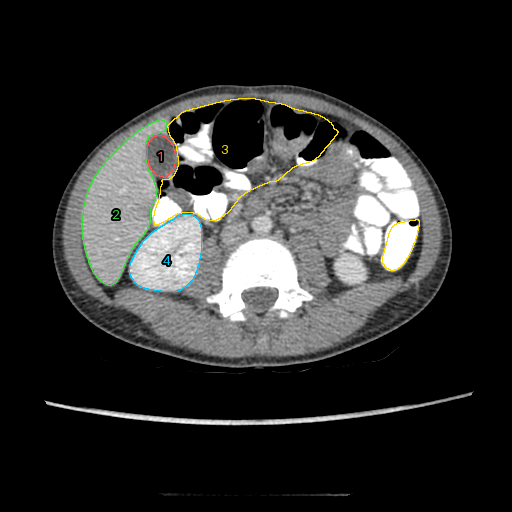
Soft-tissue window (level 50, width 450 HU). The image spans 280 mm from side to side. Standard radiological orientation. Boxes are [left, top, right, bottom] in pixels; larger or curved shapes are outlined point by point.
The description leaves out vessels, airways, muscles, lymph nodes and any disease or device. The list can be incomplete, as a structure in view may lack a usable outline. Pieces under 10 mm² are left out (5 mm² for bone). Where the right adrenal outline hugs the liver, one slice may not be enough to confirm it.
Axial CT image, 8 y, male, IV and oral contrast given.
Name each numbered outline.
1: gallbladder
2: liver
3: large intestine
4: right kidney
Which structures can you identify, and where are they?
| Organ or tissue | Where |
|---|---|
| Liver | outline 159,119 167,122 165,130 150,135 145,143 147,167 156,188 150,222 132,248 117,281 107,285 93,273 84,249 81,226 86,193 105,161 134,133 |
| Gallbladder | [147, 135, 175, 177] |
| Small intestine | outline 275,185 280,185 289,189 270,200 259,212 250,214 246,211 244,208 244,201 251,194 263,188; outline 352,128 371,133 390,150 415,190 419,214 393,220 385,229 382,248 377,255 341,252 327,256 314,233 288,227 280,217 285,213 315,212 332,194 320,181 293,171 317,162 340,134 |
| Large intestine | outline 238,98 281,103 318,114 331,122 338,132 314,160 293,167 276,181 246,192 220,218 209,220 196,213 182,212 154,224 161,180 170,178 178,165 176,146 167,125 185,110; [382, 219, 419, 270] |
| Right kidney | outline 182,214 195,216 201,226 201,253 193,279 178,291 153,290 137,285 129,274 129,265 136,250 151,232 |
| Left kidney | [333, 253, 367, 284] |
| Bones | outline 263,239 270,239 288,250 297,272 298,285 312,297 302,300 292,312 285,309 286,315 282,317 282,309 274,308 278,298 278,290 275,287 250,287 241,293 244,306 240,311 243,319 232,320 229,316 224,316 217,302 209,302 207,298 222,290 222,273 232,254 250,240 |
| Skin surface | outline 267,85 304,87 342,100 394,133 421,160 443,197 451,227 449,264 436,294 406,323 373,341 327,359 276,367 200,365 133,345 94,325 76,309 62,288 52,247 58,205 79,165 117,128 170,98 210,86 |